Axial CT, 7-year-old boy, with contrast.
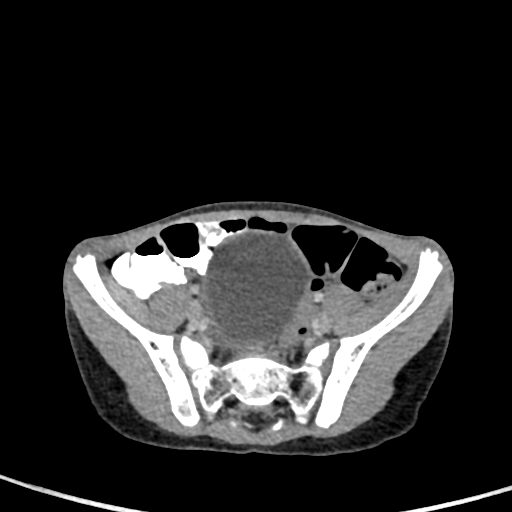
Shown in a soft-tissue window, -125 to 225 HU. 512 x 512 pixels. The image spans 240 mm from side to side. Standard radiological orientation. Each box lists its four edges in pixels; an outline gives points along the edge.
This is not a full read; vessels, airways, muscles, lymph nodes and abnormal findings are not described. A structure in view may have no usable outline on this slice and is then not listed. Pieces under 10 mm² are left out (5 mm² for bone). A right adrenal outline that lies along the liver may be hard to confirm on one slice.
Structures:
The small intestine is at outline (253, 215) (286, 222) (288, 232) (278, 233) (250, 229) (229, 236) (212, 253) (205, 273) (200, 277) (189, 274) (171, 256) (159, 232) (165, 226) (176, 222) (207, 221). The large intestine is at outline (152, 235) (158, 235) (161, 238) (168, 257) (185, 271) (187, 281) (185, 283) (165, 283) (145, 299) (138, 297) (131, 289) (117, 281) (111, 270) (114, 262) (122, 254); outline (298, 223) (348, 226) (386, 249) (400, 265) (402, 276) (390, 290) (376, 297) (364, 295) (328, 278) (326, 286) (313, 298) (313, 312) (306, 332) (295, 345) (283, 349) (279, 339) (294, 320) (310, 280) (308, 264) (290, 234). Urinary bladder at outline (251, 231) (277, 234) (291, 241) (305, 262) (308, 280) (297, 311) (282, 333) (262, 343) (235, 345) (220, 334) (208, 315) (205, 279) (217, 250) (234, 236). Bones: outline (87, 255) (93, 256) (98, 275) (110, 297) (130, 318) (151, 332) (170, 335) (173, 338) (172, 348) (187, 380) (199, 417) (195, 424) (184, 425) (176, 417) (171, 408) (165, 384) (146, 349) (128, 329) (98, 304) (75, 273) (73, 267) (77, 257) (83, 258); outline (184, 336) (202, 346) (207, 362) (214, 367) (258, 357) (297, 370) (303, 366) (310, 367) (312, 365) (306, 362) (310, 351) (327, 343) (327, 355) (316, 367) (321, 377) (321, 389) (310, 408) (301, 415) (305, 421) (298, 419) (291, 402) (278, 396) (266, 404) (254, 405) (247, 404) (235, 395) (226, 398) (215, 411) (205, 409) (192, 380) (195, 370) (185, 362) (181, 351) (180, 344); left=274, top=422, right=281, bottom=429; outline (427, 249) (437, 252) (437, 260) (442, 267) (429, 291) (405, 319) (369, 348) (348, 388) (336, 420) (327, 427) (318, 425) (316, 417) (334, 357) (341, 345) (340, 340) (371, 329) (399, 305) (414, 282) (420, 254). Skin surface: outline (222, 202) (298, 204) (358, 226) (422, 236) (444, 251) (453, 271) (451, 334) (427, 399) (416, 421) (405, 433) (377, 447) (344, 455) (236, 455) (146, 445) (119, 434) (100, 417) (85, 391) (66, 329) (62, 282) (70, 253) (86, 239) (163, 222) (194, 208).